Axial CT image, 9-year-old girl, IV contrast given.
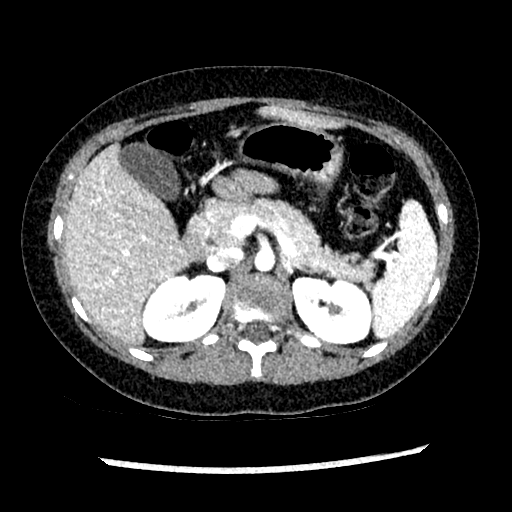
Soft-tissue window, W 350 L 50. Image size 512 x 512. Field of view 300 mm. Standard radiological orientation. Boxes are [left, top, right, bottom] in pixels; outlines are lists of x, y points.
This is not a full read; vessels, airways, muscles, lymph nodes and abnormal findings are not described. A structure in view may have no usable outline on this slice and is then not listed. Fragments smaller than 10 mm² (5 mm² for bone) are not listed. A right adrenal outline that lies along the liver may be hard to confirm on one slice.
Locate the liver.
Outline 113,143 119,144 116,161 121,170 157,198 168,211 190,264 159,282 147,296 140,314 145,335 141,343 113,335 94,319 74,287 66,260 66,221 76,183 96,155; outline 265,106 279,107 319,116 339,122 343,125 340,127 322,128 287,120 262,117 258,114 258,109.
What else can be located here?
- Spinal canal: [244, 320, 268, 342]
- Gallbladder: [118, 143, 180, 200]
- Spleen: outline 411,198 419,202 435,236 436,266 425,293 407,320 391,334 378,338 373,332 372,292 377,281 398,257 399,215 404,203
- Stomach: outline 272,123 288,123 319,130 332,136 340,146 343,155 342,167 323,203 320,203 313,186 307,181 275,169 246,163 238,157 242,138 252,130
- Pancreas: outline 264,198 281,200 302,213 315,228 322,246 327,246 337,254 356,251 364,258 373,260 377,270 371,291 361,282 296,268 293,265 296,251 292,241 281,233 269,232 260,219 251,215 236,216 230,223 240,246 209,248 197,217 208,200 250,203
- Duodenum: [182, 219, 206, 263]
- Small intestine: [211, 168, 281, 201]
- Large intestine: [144, 119, 195, 156]; outline 361,142 378,142 386,147 395,165 395,177 388,190 372,207 378,217 377,227 368,234 351,239 345,234 344,225 349,210 360,201 352,183 348,155 351,148
- Right kidney: outline 201,274 220,278 225,287 211,327 204,334 188,341 161,341 150,336 144,328 142,316 152,292 168,279 181,275 192,279
- Left kidney: outline 298,277 324,279 329,284 340,280 360,288 368,299 371,312 366,336 355,342 338,344 314,334 299,316 294,303 292,284
- Skeleton: [53, 216, 63, 238]; [72, 297, 87, 320]; [129, 348, 152, 360]; [203, 334, 218, 344]; outline 236,304 242,310 251,308 259,309 264,314 266,314 268,318 253,318 251,320 242,322 235,317 236,310 234,306; outline 243,339 255,345 259,345 270,340 276,345 276,348 273,351 266,351 262,355 260,361 261,375 257,377 252,375 251,372 253,367 251,355 246,350 241,350 238,347 239,342; [300, 335, 320, 347]; [364, 342, 386, 357]; [427, 278, 439, 302]; [438, 204, 447, 223]
- Outer skin contour: outline 207,66 297,66 357,78 387,92 416,113 442,139 461,166 473,194 479,225 477,268 469,297 443,341 410,374 376,397 354,405 297,415 190,415 156,409 126,397 94,376 65,349 42,318 26,279 21,247 26,198 42,162 85,115 115,94 162,74